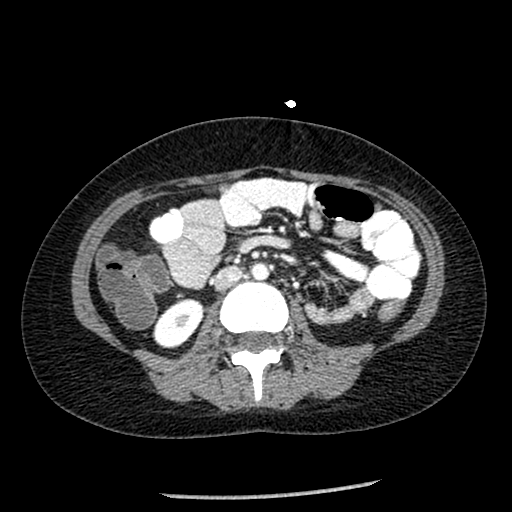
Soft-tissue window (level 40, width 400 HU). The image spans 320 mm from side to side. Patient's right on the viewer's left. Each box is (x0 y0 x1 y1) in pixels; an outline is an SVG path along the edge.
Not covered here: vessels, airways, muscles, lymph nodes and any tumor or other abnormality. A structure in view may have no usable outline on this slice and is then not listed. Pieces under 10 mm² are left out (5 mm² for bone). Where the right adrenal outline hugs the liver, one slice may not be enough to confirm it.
CT, axial slice, girl aged 12, IV and oral contrast given.
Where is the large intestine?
Outline M106 242H113L131 251L136 257L144 254L157 255L169 274V287L154 299L155 319L144 329L133 330L122 325L100 292L94 259L99 248Z; (201 183 229 193); (376 299 405 321).
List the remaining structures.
- Small intestine: outline M262 176L357 188L369 193L380 209L399 212L411 227L414 243L422 258L409 295L405 299L377 298L364 314H357L347 321L314 323L306 312L305 303L315 302L329 310L337 308L361 284L325 261L320 256L322 249L329 248L368 266L374 267L377 262L362 247L358 237L335 234L332 230L334 223L328 219L323 221L318 232L312 231L308 222V205L301 218L286 209L272 208L261 214L262 219L256 225L227 227L222 261L205 286L187 288L178 285L158 243L149 233L151 219L164 210L182 206L199 197L218 199L235 181Z; outline M257 235H274L282 238H288L291 241V245L288 248H282L268 244H262L256 245L246 252L241 253L237 247L238 244L246 238Z
- Right kidney: (152 298 204 348)
- Skeleton: outline M246 282L266 284L280 293L288 311L287 321L282 329L276 332L265 330L232 332L224 326L220 319L223 302L234 288Z; outline M280 348H282V350L279 354V360L275 363H268L263 369L261 381V397L257 400L254 394L251 374L244 366L234 364L232 362V355L238 351L244 350L258 354L265 349H274L278 351Z
- Outer skin contour: outline M237 116L289 117L343 130L368 140L420 174L464 222L483 267L487 299L485 323L477 350L462 377L445 396L424 411L373 429L332 435L256 432L156 439L126 435L84 421L56 404L38 383L22 339V298L36 253L58 216L97 174L137 146L183 126Z